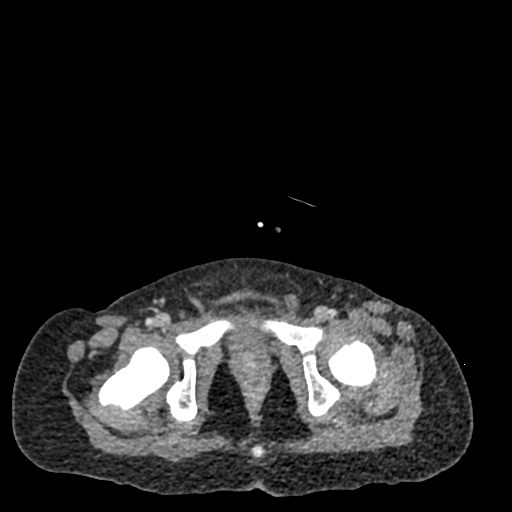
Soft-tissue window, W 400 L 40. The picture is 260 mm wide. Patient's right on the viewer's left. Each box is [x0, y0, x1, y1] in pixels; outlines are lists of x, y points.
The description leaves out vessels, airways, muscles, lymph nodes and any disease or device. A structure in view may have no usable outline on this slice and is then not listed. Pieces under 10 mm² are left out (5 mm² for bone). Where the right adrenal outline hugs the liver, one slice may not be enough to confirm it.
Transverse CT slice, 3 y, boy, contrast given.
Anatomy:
| Structure | Location |
|---|---|
| Prostate | [228, 326, 267, 350]; about 2.0 cm² on this slice |
| Right proximal femur | outline 143,347 154,349 167,363 169,372 165,381 130,407 120,408 101,404 98,395 104,382 122,369 132,356; about 6.8 cm² on this slice |
| Left femoral head | [329, 338, 376, 385]; about 4.5 cm² on this slice |
| Other bones | [166, 359, 196, 421]; outline 216,321 226,321 229,323 230,326 211,345 201,345 192,354 187,352 176,341 176,338 178,336 194,332; outline 268,321 285,322 294,326 304,328 317,328 321,330 321,338 315,344 313,349 302,352 297,345 288,344 282,341 274,331 270,328 267,328 265,326; outline 308,355 313,355 315,357 315,366 317,372 329,382 339,393 339,397 327,409 325,413 318,416 313,415 308,408 309,393 304,373 304,358 |
| Outer skin contour | outline 235,257 278,260 357,282 415,311 432,324 452,350 470,395 472,432 461,457 442,472 413,482 380,483 291,496 259,491 169,495 49,471 23,453 12,426 13,385 30,340 48,319 64,310 101,308 178,270 |